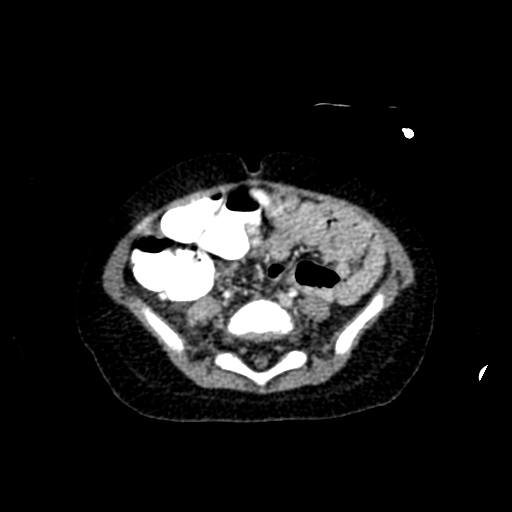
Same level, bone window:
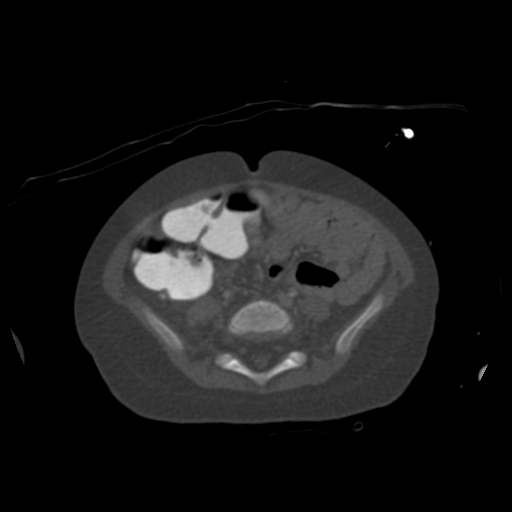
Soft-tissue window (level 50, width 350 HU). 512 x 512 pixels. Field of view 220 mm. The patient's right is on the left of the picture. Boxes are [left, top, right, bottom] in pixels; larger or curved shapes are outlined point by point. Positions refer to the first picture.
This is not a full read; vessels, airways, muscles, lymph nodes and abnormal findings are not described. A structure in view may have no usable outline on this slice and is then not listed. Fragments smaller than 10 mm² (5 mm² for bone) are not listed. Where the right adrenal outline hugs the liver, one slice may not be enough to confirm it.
CT, axial slice, girl under 2 years old, with intravenous and oral contrast.
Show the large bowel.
Outline 245,185 263,188 270,202 261,210 261,226 250,241 249,252 237,259 220,259 215,263 215,280 208,293 188,302 166,301 153,297 133,279 128,271 128,259 140,232 174,206; outline 300,258 320,262 332,268 341,276 341,291 333,302 294,287 289,283 286,274 275,281 270,281 266,278 266,269 270,262 277,261 291,265 295,260; area 23.0 cm².
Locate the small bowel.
Outline 269,188 292,192 302,200 323,200 346,206 378,228 385,241 387,259 381,278 369,293 350,305 338,304 344,277 338,269 323,261 312,246 296,247 285,261 270,259 260,263 250,256 252,240 264,225 263,210 272,203; area 15.7 cm².
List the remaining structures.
- Bone: outline 146,309 164,323 178,337 181,341 181,349 178,350 173,348 163,339 148,321 144,312; outline 293,351 303,353 305,356 305,360 299,366 277,373 263,383 259,383 242,373 223,368 216,362 218,356 227,353 237,358 251,371 255,373 265,373 280,363 290,352; [228, 300, 291, 334]; outline 378,295 382,296 382,306 380,309 369,318 357,331 348,348 343,352 338,352 336,350 336,343 340,335
- Body surface (skin): outline 280,152 310,156 355,176 390,201 422,237 435,267 437,298 431,334 419,367 406,387 389,402 332,419 255,423 176,422 134,411 109,388 77,327 75,300 78,281 95,239 129,196 149,179 178,162 211,153 225,153 255,161